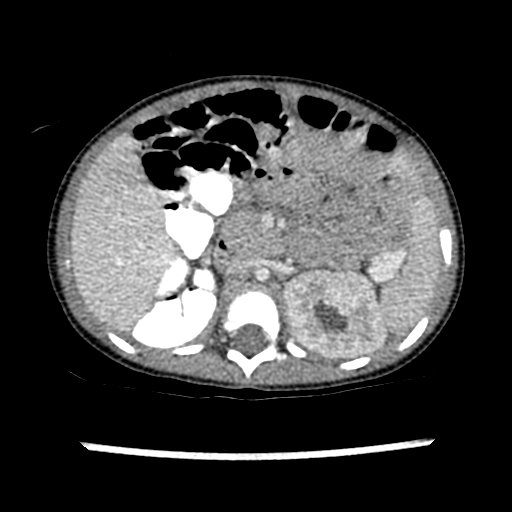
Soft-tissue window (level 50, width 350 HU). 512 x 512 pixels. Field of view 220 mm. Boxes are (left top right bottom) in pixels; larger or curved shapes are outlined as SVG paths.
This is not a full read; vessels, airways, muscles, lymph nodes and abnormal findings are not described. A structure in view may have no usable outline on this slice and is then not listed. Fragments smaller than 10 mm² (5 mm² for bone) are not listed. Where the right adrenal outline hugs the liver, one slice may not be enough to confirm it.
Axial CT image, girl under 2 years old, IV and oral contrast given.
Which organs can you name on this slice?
Spinal canal, liver, spleen, pancreas, duodenum, small intestine, large intestine and left kidney.
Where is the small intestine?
Outline M257 86H275L331 100L385 126L406 142L420 163L425 181V192L418 198L413 214L410 242L405 247L376 253L358 271L303 272L269 250L268 230L264 225L251 217L238 216L227 222L220 229L221 235L213 239L211 263L215 271H224L233 258L221 278L219 302L213 318L197 337L185 344L161 348L144 345L132 336L131 329L152 303L178 253L164 229L161 211L126 143V134L131 127L170 108L207 96Z.
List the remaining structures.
- Spinal canal: outline M247 323H256L260 325L266 334V342L263 349L252 357H248L242 354L237 346V333L239 329Z
- Liver: outline M119 136L123 138L137 174L159 212L163 231L175 255L168 274L141 316L125 330L102 321L86 302L76 278L73 250V212L78 192L96 157Z
- Spleen: outline M423 196L431 201L437 219V273L421 318L409 330L392 333L384 324L378 293L381 286L392 281L404 266L410 248L418 201Z
- Pancreas: outline M232 221H249L254 225L257 243V253L255 256L247 258L238 257L229 243L223 237L222 230L224 225Z
- Duodenum: outline M217 236H223L233 251V257L225 269L222 271L215 270L212 263L214 239Z
- Large intestine: outline M396 249H401L405 255L404 266L398 275L388 281L373 280L369 276L367 271L368 262L377 255L385 254L389 251Z
- Left kidney: outline M311 271L351 272L371 283L386 332L385 341L379 348L350 357H326L300 341L288 317L285 287L294 277Z
- Skeleton: (109 334 133 352); (175 344 201 354); outline M249 292L262 293L268 296L275 305L279 327L273 338H271L263 327L257 323L247 322L231 330H228L224 326L229 320L228 314L230 307L236 298Z; outline M269 347H272L278 354L285 355V357L279 359L275 357L270 360L261 361L248 376L238 363L230 359L227 355L230 350H234L239 352L249 360Z; (287 341 304 357); (341 357 368 369); outline M424 318L427 320V323L421 334L410 345L400 349L399 347L403 341L417 324Z; (440 229 451 263)
- Outer skin contour: outline M224 76L255 79L287 76L356 94L414 130L435 155L459 209L465 244L463 279L455 306L443 328L404 367L377 379L313 391L218 389L129 369L85 341L64 314L48 273L46 238L56 192L76 155L99 130L141 100L173 86Z